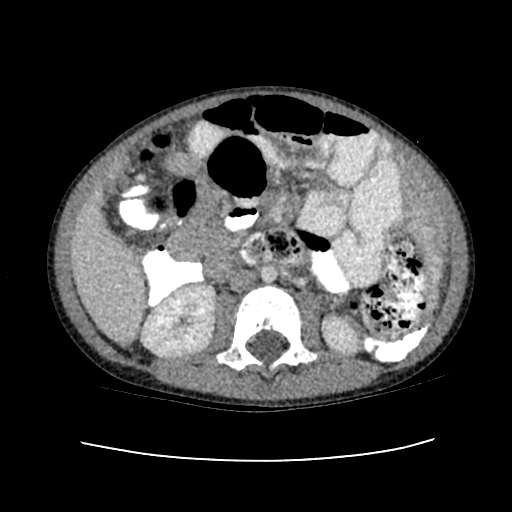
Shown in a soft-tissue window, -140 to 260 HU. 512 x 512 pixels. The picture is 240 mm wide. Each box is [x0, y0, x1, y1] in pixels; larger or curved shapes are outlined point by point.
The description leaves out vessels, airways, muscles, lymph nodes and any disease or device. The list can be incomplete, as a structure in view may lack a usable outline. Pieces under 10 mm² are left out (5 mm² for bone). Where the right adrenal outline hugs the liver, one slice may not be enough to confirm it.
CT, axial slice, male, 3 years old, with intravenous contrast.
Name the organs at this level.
Liver, large bowel, right kidney, small bowel and left kidney.
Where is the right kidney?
Outline 195,282 210,284 215,291 215,317 211,340 203,350 196,353 173,358 159,357 140,342 142,326 159,302 178,288; area 9.7 cm².
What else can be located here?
- Liver: outline 96,187 103,190 101,212 108,227 132,252 144,280 145,312 133,341 127,347 118,345 93,321 78,295 72,272 70,245 74,223 82,202; area 16.4 cm²
- Large bowel: outline 168,125 173,127 176,145 160,157 157,174 167,187 176,178 193,178 197,198 183,221 166,238 165,247 174,260 199,261 205,280 179,285 149,309 141,261 144,250 118,226 114,198 135,146 148,134; outline 280,225 289,227 296,234 309,257 309,282 300,289 294,289 282,282 277,270 270,263 258,266 247,265 238,252 242,241 251,233; outline 395,225 405,227 419,244 425,264 427,292 424,316 434,315 435,318 408,356 401,361 385,363 372,359 365,352 362,323 346,302 352,293 378,281 384,233; area 41.0 cm²
- Small bowel: outline 266,92 301,96 363,120 397,143 419,166 439,199 449,238 445,272 433,313 428,315 426,257 417,237 403,223 390,224 381,234 375,282 336,295 328,295 317,287 308,247 286,223 259,227 247,233 236,250 243,266 219,284 207,280 199,259 176,259 172,256 167,247 168,238 195,208 199,190 192,175 165,179 159,171 160,160 179,146 182,125 196,112 231,96; area 83.3 cm²
- Left kidney: [321, 314, 361, 354]; area 2.6 cm²
- Bone: outline 266,286 275,287 292,299 299,316 301,343 316,357 307,362 300,361 296,365 283,362 273,367 274,362 289,349 290,342 282,333 270,326 268,329 263,327 245,342 247,351 260,364 248,364 238,370 219,362 217,355 227,352 231,347 236,314 242,300 252,290
- Body surface (skin): outline 249,91 320,93 379,118 413,142 435,163 463,207 474,253 473,288 464,318 448,345 427,367 387,391 342,403 288,410 211,403 152,391 125,383 101,369 77,346 58,316 48,283 48,241 60,202 80,170 123,132 172,105 199,96